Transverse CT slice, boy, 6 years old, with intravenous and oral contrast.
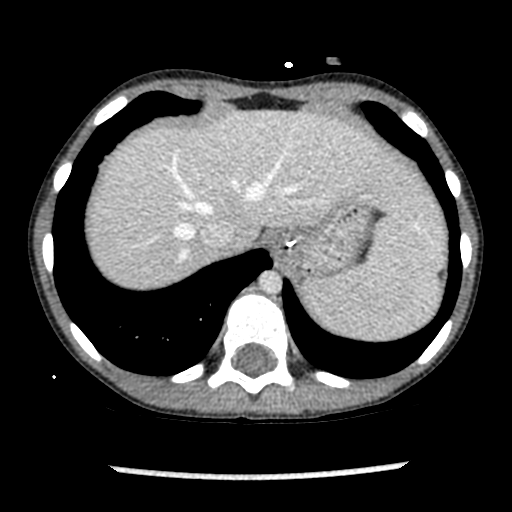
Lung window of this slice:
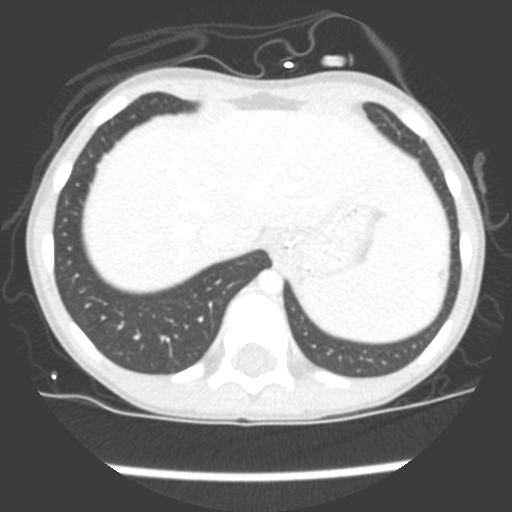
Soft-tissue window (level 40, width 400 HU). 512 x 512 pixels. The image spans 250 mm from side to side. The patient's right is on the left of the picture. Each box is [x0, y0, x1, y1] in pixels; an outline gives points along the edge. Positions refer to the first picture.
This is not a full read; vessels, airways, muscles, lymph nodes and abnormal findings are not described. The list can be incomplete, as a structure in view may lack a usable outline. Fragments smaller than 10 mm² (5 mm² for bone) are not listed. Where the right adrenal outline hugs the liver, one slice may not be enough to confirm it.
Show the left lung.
Outline 366,102 374,102 390,110 425,141 435,157 455,204 461,276 451,312 412,361 385,375 348,377 315,365 300,350 284,308 282,293 286,282 308,318 327,334 353,342 386,344 417,334 436,318 444,302 450,276 450,228 442,203 418,161 385,137 366,116 363,109.
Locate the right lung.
Outline 149,92 165,92 195,102 197,107 189,112 155,115 136,125 104,153 95,166 83,204 81,233 87,257 97,273 115,288 143,294 165,290 213,264 254,250 262,250 269,257 268,267 230,299 219,330 203,356 192,365 166,375 125,369 99,351 66,310 54,277 52,229 56,203 78,155 101,124.
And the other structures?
Vertebral canal: outline 246,345 259,345 264,347 269,352 270,361 266,370 261,374 246,374 239,367 235,354 240,347
Liver: outline 220,111 293,111 327,116 398,152 413,165 439,203 447,256 436,248 424,231 406,219 344,197 311,227 263,225 246,250 207,263 167,285 130,288 115,283 92,259 85,227 90,195 104,160 129,136 154,121
Spleen: outline 385,218 408,222 433,242 446,264 440,303 426,322 400,337 362,340 333,333 311,316 295,289 307,279 343,272 361,261 376,223
Stomach: outline 344,200 353,200 371,210 370,227 355,258 346,265 325,273 293,277 283,273 276,264 274,252 262,244 263,235 270,230 312,230
Bone: [42, 234, 53, 270]; [54, 163, 70, 190]; [71, 324, 100, 359]; [94, 96, 126, 124]; [173, 365, 201, 383]; outline 250,294 264,297 281,312 287,342 285,366 292,379 291,382 282,385 273,381 254,393 231,380 213,388 208,384 208,380 218,371 225,357 224,336 228,330 230,309 236,300 with a hole 249,341 261,343 274,351 279,363 273,371 253,379 231,367 229,359 235,349; [317, 372, 348, 387]; [402, 112, 427, 135]; outline 447,322 450,322 451,326 445,341 426,362 420,363 418,360; [446, 171, 459, 196]; [460, 234, 471, 266]
Body surface (skin): outline 168,69 201,70 252,80 281,80 327,71 353,72 393,87 425,113 469,184 483,240 480,274 469,317 453,347 433,369 393,398 363,409 307,421 217,421 172,416 142,408 116,393 75,359 54,331 34,282 28,255 32,210 52,163 92,110 123,83 149,72